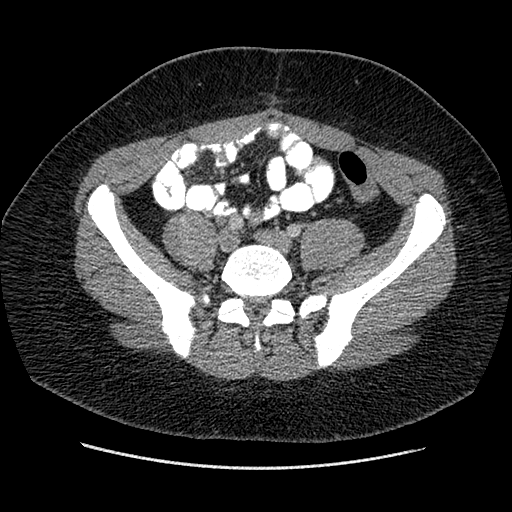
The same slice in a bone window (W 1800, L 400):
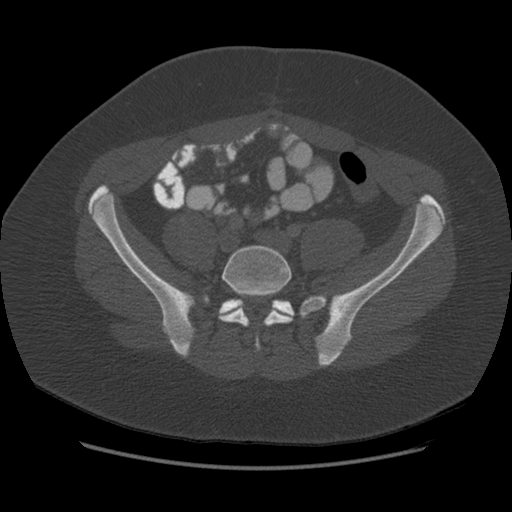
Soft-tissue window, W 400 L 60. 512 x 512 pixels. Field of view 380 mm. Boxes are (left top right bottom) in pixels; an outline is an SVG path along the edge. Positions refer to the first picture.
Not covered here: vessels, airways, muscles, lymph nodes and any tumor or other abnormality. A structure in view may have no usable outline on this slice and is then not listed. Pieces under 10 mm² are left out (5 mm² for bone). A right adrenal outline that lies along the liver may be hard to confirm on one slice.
Axial CT image, girl, 14 years old, IV and oral contrast given.
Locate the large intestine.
Outline M345 148L357 152L364 160L367 168L372 174L377 186V193L373 199L361 202L350 193L338 164V154Z.
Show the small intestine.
Outline M273 124H284L334 169L331 188L316 205L280 212L269 221L255 223L240 212L219 217L184 207L170 210L152 194L151 185L156 173L177 149L192 144H219L239 138L259 126L257 134L230 163L219 164L204 157L188 165L182 175L190 185L218 184L247 171L237 199L244 204L267 199L270 191L264 165L279 149L266 137L268 126Z.
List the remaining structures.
- Bones: outline M103 184L114 197L119 226L132 249L157 275L193 297L194 304L189 308L187 315L194 330L186 356L179 354L173 348L168 335L163 331L161 324L163 316L155 296L128 269L88 211L90 196Z; (204 295 208 302); outline M234 298L240 299L243 302V311L249 320V323L246 326L237 322L222 321L218 318V310L221 304L228 299Z; outline M253 245H262L276 250L284 258L291 270V277L288 282L273 294L263 296L241 295L235 292L221 277L230 256L240 248Z; (255 336 260 349); outline M275 299L287 300L290 303L294 312V315L292 317L293 318L291 321L287 323H273L271 325H266L263 322V320L272 309L271 304L272 301Z; outline M321 294L325 296V305L319 309L310 311L304 317H302L300 314V308L302 303L310 296H318Z; outline M424 194H429L443 210L446 221L440 234L396 278L361 306L351 324L352 337L329 365L321 366L318 363L315 338L327 325L332 297L359 287L395 259L407 241L413 226L416 205Z
- Skin surface: outline M228 46L329 50L383 64L434 98L469 131L488 155L497 173L510 219V293L487 363L472 390L458 402L418 423L356 441L288 444L188 439L134 429L94 415L44 390L30 375L14 338L1 293V219L6 210L51 149L127 85L154 67L179 56Z